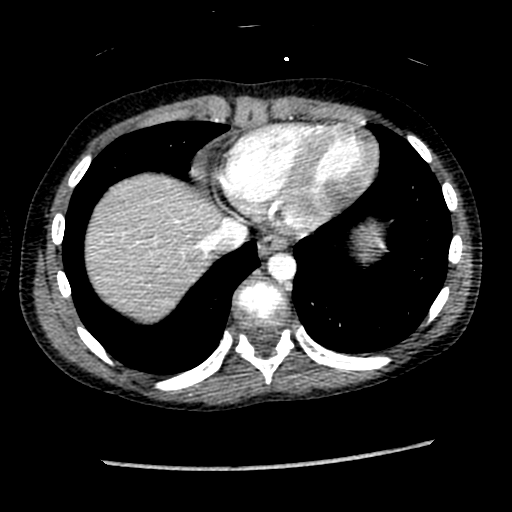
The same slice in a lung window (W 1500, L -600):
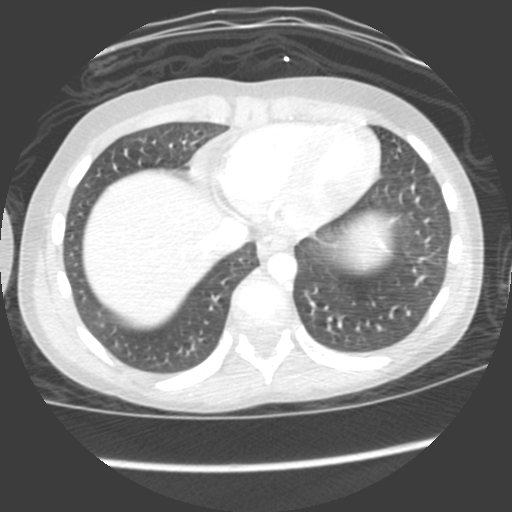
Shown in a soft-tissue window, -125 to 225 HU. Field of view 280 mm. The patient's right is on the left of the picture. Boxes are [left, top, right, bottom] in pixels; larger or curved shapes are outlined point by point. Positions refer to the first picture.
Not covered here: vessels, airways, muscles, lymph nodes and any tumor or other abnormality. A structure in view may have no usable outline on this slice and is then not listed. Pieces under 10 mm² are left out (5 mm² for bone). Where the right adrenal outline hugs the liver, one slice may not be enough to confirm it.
CT, axial slice, 10 y, boy, with intravenous contrast.
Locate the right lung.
Outline 168,122 211,122 226,126 226,129 203,144 192,155 185,170 138,171 113,182 104,190 90,211 82,237 82,263 93,293 127,324 148,328 166,320 220,259 243,245 249,242 255,245 259,264 233,290 223,331 210,354 188,369 154,373 120,361 84,324 64,268 63,244 70,200 96,157 121,136.
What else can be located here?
Liver: outline 145,173 176,178 193,186 226,217 233,232 222,253 186,291 179,303 154,323 136,321 107,305 93,288 84,259 87,227 98,201 118,181
Heart: outline 284,121 355,124 368,129 379,147 375,177 348,208 307,232 289,235 248,223 227,211 213,199 204,177 206,158 219,139 240,128
Spinal canal: [249, 326, 278, 352]
Esophagus: [258, 235, 280, 255]
Left lung: outline 373,125 387,128 405,140 430,169 441,189 451,227 445,276 422,319 403,339 374,351 338,351 315,340 300,320 292,297 298,270 294,247 305,238 315,238 324,226 341,220 340,232 330,244 337,257 356,266 370,267 390,255 391,217 381,214 348,215 380,176 380,143 371,128
Bones: [51, 214, 64, 244]; [57, 271, 70, 297]; [69, 156, 90, 185]; outline 79,327 84,329 98,342 102,347 105,355 110,361 107,362 102,359 84,343 78,333; outline 226,332 231,337 231,343 222,357 218,368 213,373 192,385 182,387 179,389 166,389 160,386 165,381 183,374 204,362 221,344; outline 285,330 288,331 289,339 293,344 293,347 288,351 278,364 271,374 271,380 267,383 263,373 246,359 242,354 238,352 236,350 236,347 239,343 240,336 243,335 253,348 253,355 255,357 263,360 270,359 277,354 276,347; outline 300,327 302,327 304,332 316,344 331,352 344,356 361,358 383,357 387,358 387,361 379,367 364,370 348,370 320,363 313,359 305,351 299,342 297,338 297,331; [408, 136, 431, 161]; [429, 287, 449, 319]; [443, 183, 457, 210]; [449, 236, 462, 262]
Skin surface: outline 200,78 234,82 288,78 349,80 377,88 405,102 437,131 467,178 481,227 482,269 477,301 466,328 450,347 397,377 364,389 318,399 277,401 223,411 179,411 129,401 76,381 46,356 26,325 14,283 1,278 1,229 15,232 20,228 47,168 68,135 86,115 128,93 165,82